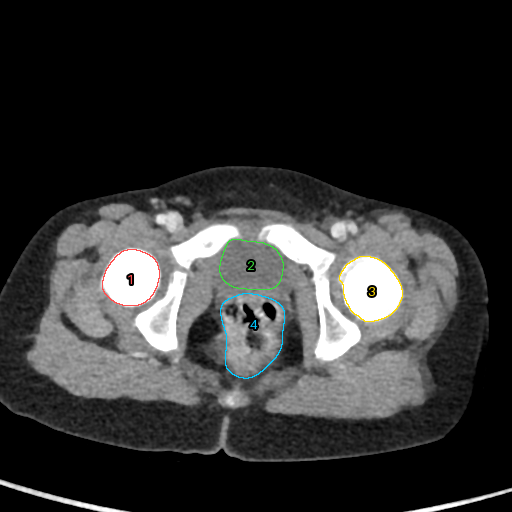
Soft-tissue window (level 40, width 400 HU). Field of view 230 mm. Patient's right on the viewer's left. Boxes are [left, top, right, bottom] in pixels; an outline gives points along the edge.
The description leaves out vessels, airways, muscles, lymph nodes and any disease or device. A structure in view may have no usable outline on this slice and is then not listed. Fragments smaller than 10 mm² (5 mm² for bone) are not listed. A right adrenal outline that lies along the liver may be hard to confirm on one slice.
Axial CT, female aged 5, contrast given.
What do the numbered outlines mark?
1: right proximal femur
2: urinary bladder
3: left proximal femur
4: rectum
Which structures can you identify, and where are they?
- Urinary bladder: outline 231,239 263,242 275,248 283,262 279,283 270,289 237,288 226,283 220,275 219,265 224,248
- Rectum: outline 242,293 271,298 284,310 282,344 278,354 262,371 248,378 238,377 226,368 226,334 220,315 222,303
- Right proximal femur: outline 127,249 136,249 149,254 157,262 159,269 159,278 153,294 145,302 138,305 116,303 102,289 102,280 106,268 117,254
- Left proximal femur: outline 359,256 370,256 384,262 401,285 402,297 399,305 384,318 364,321 354,314 346,303 339,275 347,263
- Other bones: outline 175,271 182,272 186,275 175,321 177,346 174,349 164,351 154,347 145,338 135,324 135,319 140,313 147,310 166,295; outline 216,225 232,226 237,230 238,234 229,238 215,253 205,257 194,258 188,267 180,265 172,253 172,247 177,246 189,240 201,231; outline 272,225 288,226 316,247 334,256 324,272 329,286 329,299 346,319 357,326 360,333 359,339 336,358 326,360 317,357 315,353 320,336 320,316 314,271 307,263 289,258 274,243 268,241 266,238 268,230 261,235 265,227
- Outer skin contour: outline 221,166 267,166 307,174 351,192 435,214 467,239 483,269 489,302 485,384 481,400 467,420 436,441 408,449 343,459 260,463 221,455 115,447 62,433 1,407 1,280 40,226 60,210 82,200 146,188